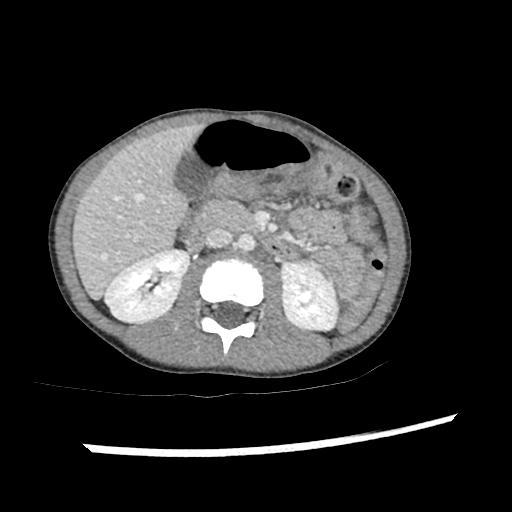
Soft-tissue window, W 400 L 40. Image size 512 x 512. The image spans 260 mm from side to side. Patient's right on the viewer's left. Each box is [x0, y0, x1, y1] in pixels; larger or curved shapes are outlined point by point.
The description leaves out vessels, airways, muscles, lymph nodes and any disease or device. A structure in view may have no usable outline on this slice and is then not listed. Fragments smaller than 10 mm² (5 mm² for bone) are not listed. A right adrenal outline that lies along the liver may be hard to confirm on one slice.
CT, axial slice, 5 y, female, contrast-enhanced.
Anatomy:
The liver is at outline 196,123 204,125 179,154 171,176 173,187 187,203 172,244 125,266 108,282 98,299 91,298 78,273 72,239 75,214 82,196 105,164 124,147 153,133; 32.1 cm². The right kidney is at outline 167,249 180,249 189,255 189,263 172,306 161,316 142,323 127,322 114,316 104,300 108,285 127,267; 11.2 cm². Gallbladder at [173, 147, 212, 201]; 3.7 cm². Large intestine: outline 315,149 331,153 355,172 361,182 361,191 355,200 339,205 329,196 317,197 306,190 291,191 285,195 263,195 252,201 212,197 201,205 200,211 189,223 183,241 177,240 180,225 189,206 206,194 218,171 252,172 264,181 275,181 284,174 308,166 313,161; outline 356,204 363,205 368,220 381,236 387,250 388,261 383,282 368,314 356,328 346,334 341,334 337,329 341,313 350,302 361,294 367,267 368,247 348,235 349,208; 20.0 cm². Duodenum: [185, 215, 212, 253]; 1.7 cm². Small intestine: outline 223,117 242,118 294,134 308,146 312,154 311,161 271,180 262,179 257,172 249,170 229,171 220,168 213,171 190,144 207,124; outline 300,204 315,209 332,207 342,212 346,220 347,236 366,248 361,291 342,309 332,280 320,267 296,260 278,264 256,237 257,233 269,231 302,247 304,245 296,235 276,220 279,211 289,211; 27.8 cm². Pancreas at [202, 199, 259, 233]; 3.6 cm². The spinal canal is at [212, 301, 246, 328]. Left kidney at outline 288,262 315,266 329,279 336,293 339,312 338,322 333,329 328,331 303,329 288,320 283,309 281,281 281,267; 8.5 cm². Spleen: [366, 207, 377, 222]. Bones at [200, 259, 263, 305]; outline 207,317 211,318 220,326 226,329 232,329 242,324 252,322 254,324 253,333 249,337 243,335 236,336 232,340 225,353 221,337 217,333 208,332 202,328 202,320. Skin surface at outline 195,108 235,116 272,112 301,120 352,150 390,186 401,205 409,230 409,272 393,317 382,333 362,351 327,369 293,377 262,379 212,373 174,373 153,369 130,359 94,333 71,310 54,275 48,238 52,211 68,178 90,155 138,124 168,112.